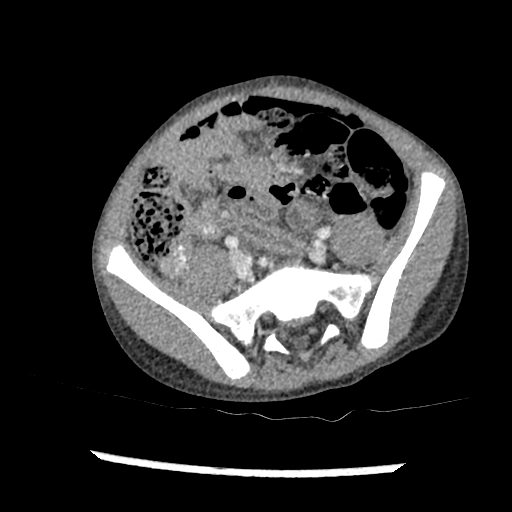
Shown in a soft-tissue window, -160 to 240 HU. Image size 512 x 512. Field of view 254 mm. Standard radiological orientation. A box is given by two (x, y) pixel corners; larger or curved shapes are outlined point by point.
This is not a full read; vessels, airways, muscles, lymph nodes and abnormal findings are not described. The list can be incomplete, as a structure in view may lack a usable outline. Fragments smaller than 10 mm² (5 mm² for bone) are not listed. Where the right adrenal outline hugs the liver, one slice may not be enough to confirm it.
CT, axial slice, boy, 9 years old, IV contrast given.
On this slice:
[{"structure": "large intestine", "location": ["outline (153, 162) (165, 162) (169, 165) (192, 212) (185, 235) (168, 258) (156, 267) (147, 265) (139, 258) (132, 246) (128, 229) (130, 202) (143, 169)", "(285, 198)-(321, 231)", "outline (366, 126) (375, 129) (383, 136) (402, 159) (408, 174) (407, 204) (399, 222) (391, 231) (384, 229) (371, 212) (348, 162) (346, 141) (356, 129)"]},
{"structure": "small intestine", "location": ["outline (252, 94) (336, 106) (353, 111) (365, 120) (366, 125) (355, 128) (346, 138) (344, 152) (368, 213) (328, 224) (322, 207) (316, 201) (305, 196) (297, 197) (285, 207) (283, 218) (290, 231) (311, 233) (303, 259) (287, 263) (277, 261) (248, 249) (238, 236) (227, 234) (219, 243) (197, 246) (183, 278) (180, 281) (169, 279) (161, 274) (160, 269) (188, 234) (194, 210) (171, 164) (167, 160) (148, 158) (192, 121) (231, 100)"]},
{"structure": "bones", "location": ["outline (119, 245) (135, 266) (159, 290) (198, 313) (243, 356) (249, 366) (244, 375) (239, 378) (230, 377) (206, 345) (176, 315) (119, 276) (108, 271) (106, 267) (110, 253) (113, 248)", "outline (285, 267) (359, 274) (368, 277) (371, 287) (364, 294) (357, 313) (350, 318) (326, 299) (317, 302) (310, 316) (293, 317) (285, 322) (266, 310) (256, 318) (248, 343) (239, 339) (228, 325) (214, 319) (212, 310) (219, 304) (237, 297)", "(264, 334)-(287, 353)", "(322, 324)-(338, 343)", "outline (424, 172) (431, 172) (440, 177) (444, 186) (427, 225) (398, 280) (390, 308) (386, 341) (377, 348) (367, 348) (362, 343) (362, 336) (368, 315) (384, 274) (406, 243) (413, 227) (420, 197) (421, 177)"]},
{"structure": "skin surface", "location": ["outline (273, 75) (306, 78) (344, 94) (405, 128) (446, 162) (457, 180) (466, 212) (468, 265) (465, 286) (453, 319) (435, 340) (354, 383) (275, 402) (239, 403) (198, 397) (151, 377) (118, 343) (102, 310) (94, 280) (94, 234) (104, 204) (120, 174) (165, 120) (206, 92)"]}]